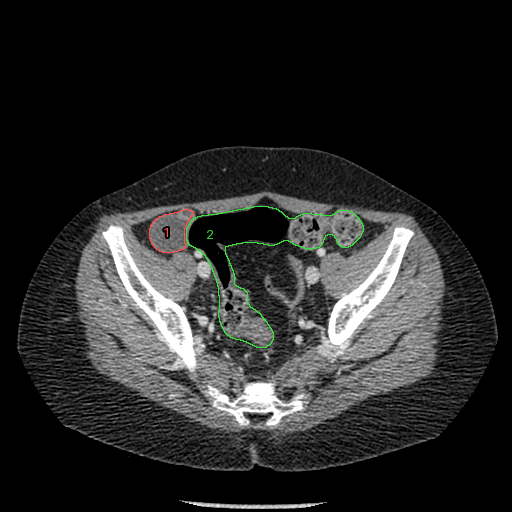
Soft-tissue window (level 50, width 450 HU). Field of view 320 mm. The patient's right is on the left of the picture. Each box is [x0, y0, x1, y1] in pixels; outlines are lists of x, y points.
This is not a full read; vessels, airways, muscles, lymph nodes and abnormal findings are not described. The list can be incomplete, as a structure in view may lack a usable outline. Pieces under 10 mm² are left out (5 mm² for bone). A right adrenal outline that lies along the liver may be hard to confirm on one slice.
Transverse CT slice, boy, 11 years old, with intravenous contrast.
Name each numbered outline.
1: small intestine
2: large intestine
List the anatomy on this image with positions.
[{"structure": "small intestine", "location": ["[149, 209, 193, 252]"], "area": "5.4 cm²"},
{"structure": "large intestine", "location": ["outline 253,206 276,208 289,218 303,213 331,215 338,210 348,210 363,225 360,237 348,247 340,246 331,234 325,236 319,247 311,249 287,240 274,245 243,242 225,247 234,283 247,292 249,305 261,314 273,332 273,339 266,347 256,347 224,332 218,317 218,287 212,269 205,256 186,240 186,228 193,218"], "area": "34.6 cm²"},
{"structure": "bones", "location": ["outline 111,226 121,228 125,245 147,282 164,297 171,299 182,308 191,331 191,346 195,359 192,368 186,365 176,351 170,349 153,320 128,293 103,235", "outline 208,382 211,382 216,390 230,399 239,398 245,393 245,388 250,384 271,384 273,387 273,395 278,400 293,401 297,399 301,402 301,408 283,415 278,422 273,425 267,423 274,414 271,411 264,413 244,411 242,415 246,422 240,423 233,414 225,413 215,406 215,398 208,392 209,391 205,386", "outline 396,228 410,230 412,235 405,247 393,283 379,303 348,336 339,345 333,343 328,334 328,325 334,306 343,295 350,293 363,283 375,269 388,248"]},
{"structure": "skin surface", "location": ["outline 229,146 301,147 342,157 425,203 462,241 487,288 495,315 496,337 477,383 459,410 435,436 378,457 327,469 279,471 258,467 244,471 214,471 155,461 96,441 66,425 47,403 22,359 17,336 26,291 50,244 82,209 95,200 181,158"]}]